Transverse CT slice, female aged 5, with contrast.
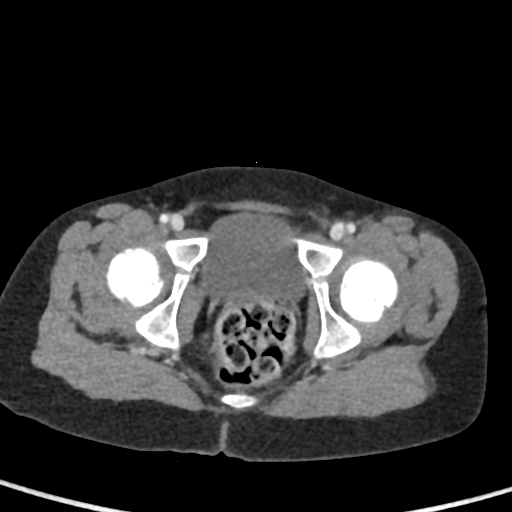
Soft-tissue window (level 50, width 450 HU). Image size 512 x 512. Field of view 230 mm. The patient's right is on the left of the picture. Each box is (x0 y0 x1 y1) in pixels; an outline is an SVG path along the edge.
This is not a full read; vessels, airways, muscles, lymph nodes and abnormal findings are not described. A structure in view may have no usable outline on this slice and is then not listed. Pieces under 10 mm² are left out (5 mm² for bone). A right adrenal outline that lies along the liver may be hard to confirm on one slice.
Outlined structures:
Urinary bladder: outline M235 212L266 214L283 223L293 242L303 277L302 290L298 295L225 297L204 285L202 272L212 228L217 221Z. Rectum: outline M238 300L279 301L290 308L295 319V346L288 366L277 378L252 389L226 386L218 378L212 363L215 324L224 308Z. Right femoral head: outline M131 247H141L154 255L163 281L159 294L142 307H133L123 302L106 285V275L111 260L121 251Z. Left femoral head: outline M362 259H372L385 264L393 272L397 284L395 301L381 318L373 321H363L353 317L344 309L340 301V287L345 273L351 265Z. Other bones at outline M178 273L188 274L189 278L177 306L175 325L178 345L174 349L152 343L136 329L135 323L143 315L169 298L172 293L174 278Z; outline M198 237H203L207 239L206 252L204 256L196 262L189 271H187L176 265L172 261L171 257L165 248V244L170 240Z; (222 395 253 407); outline M296 240L338 248L342 252L331 271L316 280L327 283L328 301L331 309L358 331L360 340L353 347L333 356L317 357L314 353L321 334L320 307L312 282V274L299 259V248Z. Skin surface at outline M224 166L282 168L310 174L432 218L464 241L483 277L489 340L485 396L478 414L468 426L448 438L388 453L321 461L259 463L220 456L116 447L62 433L1 408V284L37 235L55 218L86 202L188 172Z.